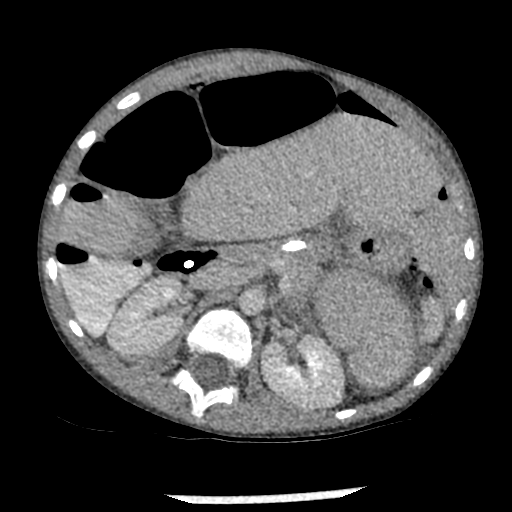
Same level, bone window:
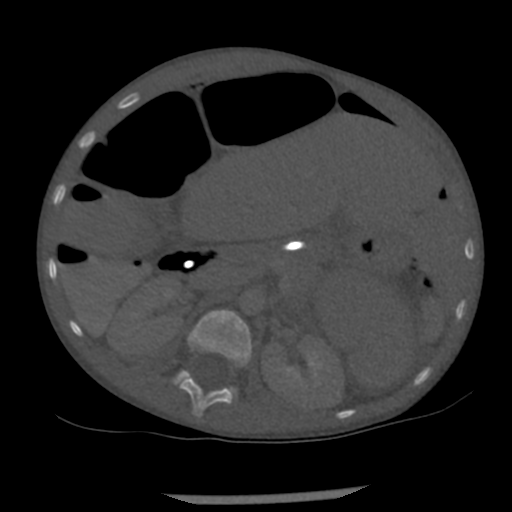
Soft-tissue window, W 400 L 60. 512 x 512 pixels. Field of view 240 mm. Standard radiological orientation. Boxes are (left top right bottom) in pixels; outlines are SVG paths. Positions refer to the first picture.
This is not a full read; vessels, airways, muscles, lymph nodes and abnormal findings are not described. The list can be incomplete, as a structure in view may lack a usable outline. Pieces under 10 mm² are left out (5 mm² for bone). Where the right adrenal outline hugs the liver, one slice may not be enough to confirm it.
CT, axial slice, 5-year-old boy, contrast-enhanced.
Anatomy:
| Organ or tissue | Where |
|---|---|
| Spinal canal | outline M205 354L219 356L225 362L227 371L222 383L218 385H207L198 381L194 376L193 365L200 356Z |
| Liver | outline M337 114L365 118L402 132L418 146L435 169L439 182L433 198L436 202L451 205L463 228L464 277L457 299L448 313L432 278L408 243L389 229L353 223L350 205L345 201H340L314 225L278 236L201 240L184 232L180 219L182 198L209 165L229 154L271 144Z |
| Gallbladder | outline M340 202L345 203L350 209V216L347 223L341 229L335 232H329L324 230L322 227V223Z |
| Spleen | outline M426 295L434 296L439 300L444 311V322L439 337L435 341L423 345L419 342V333L421 325L420 300L423 296Z |
| Stomach | outline M305 234H327L333 237L339 244V252L329 259L316 260L302 256L277 254L269 250V245L272 242Z; outline M369 231L389 232L399 237L405 243L409 252L410 261L404 270L393 276L384 275L361 267L350 259L348 248L351 239L357 234Z |
| Pancreas | outline M265 255H281L313 262L317 264L322 271L319 281L313 290L308 294L301 297L296 296L293 293L286 265L282 259H272L264 264H259L252 260L259 256Z |
| Duodenum | outline M238 243H264L267 245V251L186 277L160 271L154 266L153 262L158 255L172 250Z |
| Small intestine | outline M413 258L428 275L436 292L435 294H423L419 298L416 307H413L392 283V280L394 278L399 276L411 265Z; (436 185 447 201) |
| Large intestine | outline M273 69H303L328 78L336 91L332 111L270 142L244 149L218 150L178 195L152 207L150 212L161 232V240L143 258L150 264V272L119 303L103 332L97 337L89 335L68 302L55 263L60 215L68 187L84 153L109 126L152 96L191 82Z; outline M339 268L358 269L384 281L402 296L413 314L417 332L415 357L405 376L388 389L374 392L360 388L352 379L345 356L332 344L320 324L314 307L315 291L328 273Z |
| Right kidney | outline M162 275L177 277L180 291L171 301L156 309L151 315L158 317L178 314L183 319L181 328L166 343L147 352L125 353L112 348L108 344L106 335L118 310L141 286Z |
| Left kidney | outline M307 334L324 341L334 351L341 364L344 390L341 400L335 405L312 409L291 403L275 393L262 375L260 365L262 349L269 342H275L283 346L289 364L305 378L308 374L307 367L297 345Z |
| Bones | (46 258 56 280); (52 184 66 205); (69 320 82 336); (78 131 95 148); (117 92 139 108); outline M182 370H186L189 373L193 380L201 388L204 396L211 391L219 390L224 387L234 388L235 393L231 403H213L207 406L202 411V414L200 416L195 415L192 412L193 405L190 395L185 390L181 389L178 384H175L172 381Z; outline M222 309L234 312L248 327L251 353L247 362L243 365H240L222 353L202 350L198 346L192 348L188 343L187 338L199 320L208 312Z; (336 409 355 419); (414 367 431 385); (455 300 465 319); (464 239 473 259) |
| Skin surface | outline M218 48L271 50L383 86L425 112L446 135L463 165L475 198L483 243V271L475 313L460 349L444 373L422 397L395 416L343 433L285 441H251L205 433L146 411L104 387L72 356L50 320L38 277V227L48 187L69 146L106 102L143 74L181 56Z |